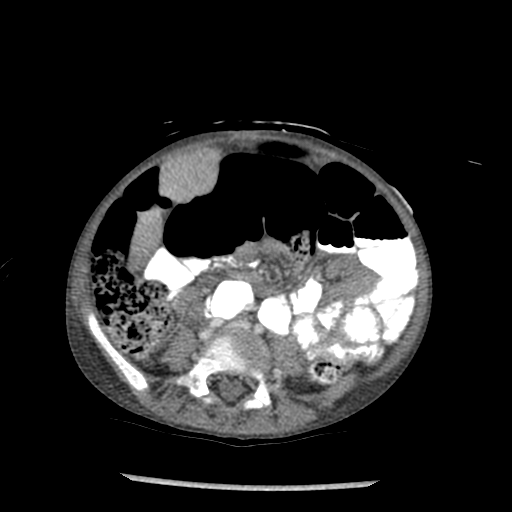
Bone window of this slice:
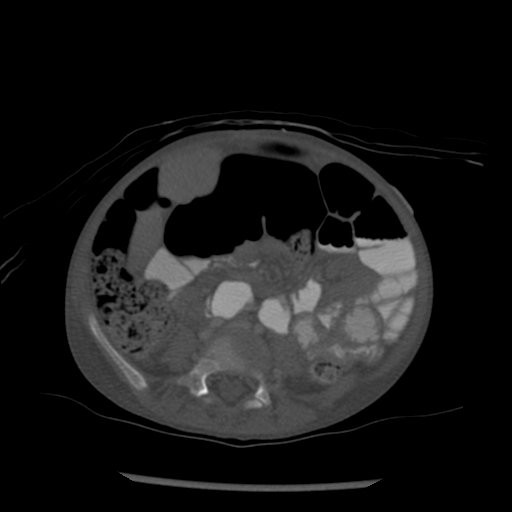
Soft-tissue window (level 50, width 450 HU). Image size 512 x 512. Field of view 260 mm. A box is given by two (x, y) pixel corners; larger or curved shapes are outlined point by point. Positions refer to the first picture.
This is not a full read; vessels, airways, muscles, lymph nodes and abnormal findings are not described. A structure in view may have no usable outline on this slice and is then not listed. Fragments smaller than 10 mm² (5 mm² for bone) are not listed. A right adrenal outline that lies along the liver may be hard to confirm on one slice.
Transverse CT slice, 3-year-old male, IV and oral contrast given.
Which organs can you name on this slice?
Large intestine, liver and small intestine.
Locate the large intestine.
Outline (154, 165) (159, 166) (156, 188) (131, 220) (124, 266) (139, 282) (161, 281) (167, 286) (166, 301) (174, 330) (160, 354) (139, 363) (112, 339) (100, 320) (91, 295) (88, 260) (92, 238) (113, 201) (130, 181); outline (269, 140) (283, 140) (302, 146) (309, 153) (311, 168) (315, 172) (334, 160) (343, 161) (360, 171) (397, 212) (407, 236) (369, 239) (354, 235) (349, 245) (317, 243) (310, 252) (267, 236) (248, 240) (226, 254) (175, 256) (171, 216) (177, 205) (207, 196) (216, 187) (222, 158) (226, 154) (256, 152) (262, 143); (309, 360)-(343, 384).
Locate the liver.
Outline (155, 204) (164, 213) (161, 236) (157, 247) (148, 260) (140, 269) (133, 271) (128, 266) (126, 259) (128, 257) (130, 240) (136, 226) (138, 214) (148, 210); outline (207, 147) (220, 147) (223, 150) (223, 154) (217, 161) (218, 173) (216, 181) (206, 193) (194, 195) (184, 202) (176, 203) (159, 192) (160, 168) (166, 159) (181, 152).
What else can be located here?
- Small intestine: outline (266, 238) (279, 241) (297, 258) (306, 258) (322, 246) (339, 242) (411, 241) (416, 262) (413, 311) (402, 332) (376, 362) (354, 367) (334, 357) (317, 356) (290, 367) (280, 348) (248, 325) (223, 327) (198, 338) (178, 323) (167, 299) (167, 288) (161, 282) (144, 276) (150, 261) (161, 248) (177, 258) (209, 259) (231, 254) (244, 244)
- Bones: outline (91, 316) (95, 318) (100, 331) (109, 344) (132, 367) (140, 373) (145, 380) (145, 387) (137, 389) (130, 383) (123, 371) (92, 332) (89, 324) (89, 318); outline (219, 339) (227, 342) (227, 348) (231, 350) (232, 355) (238, 359) (236, 361) (240, 362) (242, 367) (228, 368) (210, 373) (205, 379) (208, 392) (204, 395) (197, 396) (190, 391) (190, 387) (187, 385) (186, 381) (182, 380) (179, 383) (178, 380) (185, 378) (205, 353) (210, 350) (215, 345) (215, 342); (245, 385)-(269, 407)
- Skin surface: outline (223, 129) (294, 132) (329, 142) (401, 197) (425, 244) (431, 268) (432, 300) (427, 326) (417, 350) (385, 392) (361, 410) (332, 425) (272, 439) (231, 439) (169, 427) (136, 415) (105, 396) (84, 375) (70, 348) (65, 313) (68, 272) (78, 242) (94, 216) (113, 193) (160, 149) (187, 136)